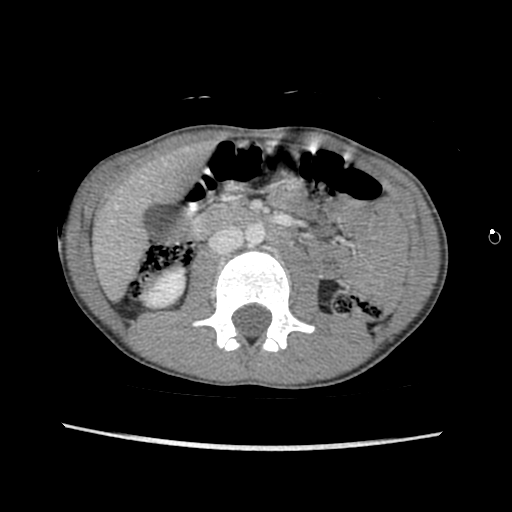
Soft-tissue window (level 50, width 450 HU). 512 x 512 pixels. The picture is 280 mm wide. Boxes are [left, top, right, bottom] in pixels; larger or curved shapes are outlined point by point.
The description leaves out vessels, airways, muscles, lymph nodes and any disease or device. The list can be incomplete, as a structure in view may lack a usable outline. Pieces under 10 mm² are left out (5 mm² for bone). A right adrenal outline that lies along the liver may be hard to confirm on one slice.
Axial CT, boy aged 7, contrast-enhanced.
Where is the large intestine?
Outline 190,240 195,240 197,245 195,255 189,269 181,264 172,264 158,269 150,274 141,284 139,299 137,301 131,300 128,291 148,247 151,244 175,246; outline 246,137 278,138 328,148 371,174 385,192 371,203 319,204 281,185 265,192 229,192 200,210 182,206 179,201 197,182 216,146 220,142; [331, 289, 387, 321].
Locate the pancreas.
At [225, 204, 257, 226].
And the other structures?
- Liver: outline 209,140 215,141 215,145 187,192 176,201 155,201 144,208 142,224 147,246 123,296 118,302 112,302 99,281 93,253 93,225 101,204 119,182 146,162 178,148
- Gallbladder: [145, 204, 191, 244]
- Duodenum: [194, 211, 227, 239]; [265, 222, 291, 246]
- Small intestine: outline 281,188 287,188 317,206 366,207 385,197 392,202 407,235 405,272 393,311 389,312 361,291 314,268 306,250 306,235 315,229 327,230 331,222 272,206 268,198
- Right kidney: [141, 266, 185, 307]
- Skeleton: outline 251,251 266,253 279,263 288,279 289,312 298,321 314,327 311,332 292,330 287,334 286,346 279,347 276,351 267,350 263,346 272,313 257,302 245,303 232,313 231,320 236,332 232,337 238,344 232,350 217,344 216,331 212,326 193,324 214,314 215,286 224,266 236,256
- Outer skin contour: outline 204,124 250,129 306,126 328,130 390,158 413,174 425,188 439,214 447,240 445,280 423,321 374,366 347,381 319,388 283,390 198,383 168,375 131,358 114,345 79,307 64,277 58,240 68,205 81,181 99,162 116,152 173,130